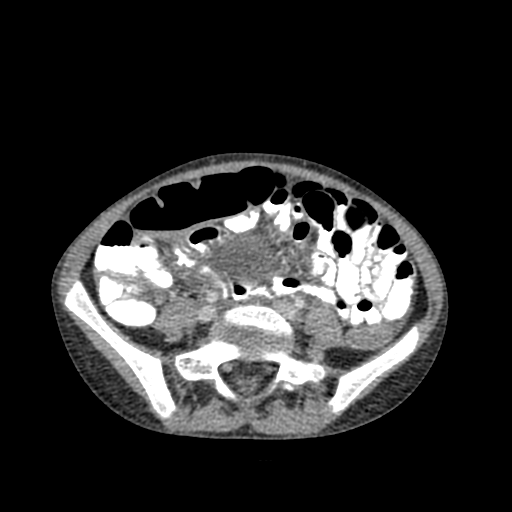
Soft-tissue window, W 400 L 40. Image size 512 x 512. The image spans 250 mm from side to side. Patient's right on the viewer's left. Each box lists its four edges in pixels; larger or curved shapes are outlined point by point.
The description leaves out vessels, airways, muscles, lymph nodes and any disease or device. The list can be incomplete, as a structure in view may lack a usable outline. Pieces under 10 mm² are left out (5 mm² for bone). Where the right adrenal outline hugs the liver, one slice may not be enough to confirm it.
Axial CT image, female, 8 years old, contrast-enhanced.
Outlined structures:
Small bowel: outline (296, 178) (326, 180) (368, 200) (400, 233) (416, 270) (411, 308) (404, 317) (381, 317) (370, 324) (350, 324) (340, 319) (324, 301) (314, 297) (291, 295) (228, 302) (215, 288) (201, 287) (190, 277) (166, 291) (152, 290) (143, 282) (135, 258) (139, 238) (155, 242) (175, 241) (202, 227) (265, 206); area 59.3 cm². Large bowel at outline (254, 164) (277, 168) (285, 174) (287, 183) (259, 206) (200, 225) (171, 239) (136, 237) (132, 245) (133, 264) (138, 282) (155, 307) (155, 318) (143, 326) (126, 325) (112, 319) (99, 299) (94, 279) (95, 250) (106, 229) (138, 199) (164, 184) (208, 172) (239, 170); left=343, top=320, right=403, bottom=348; left=345, top=206, right=363, bottom=229; area 30.8 cm². The bladder is at left=218, top=233, right=273, bottom=279; area 4.9 cm². Bone: outline (76, 282) (81, 284) (96, 312) (112, 331) (130, 345) (160, 361) (164, 383) (174, 405) (169, 415) (165, 417) (155, 409) (145, 388) (123, 357) (65, 304) (66, 297); outline (214, 341) (233, 345) (239, 354) (231, 359) (223, 361) (217, 366) (217, 372) (221, 380) (234, 395) (233, 397) (227, 397) (222, 394) (218, 390) (216, 381) (213, 378) (201, 377) (191, 380) (185, 378) (176, 365) (177, 356) (197, 350); left=226, top=306, right=290, bottom=333; outline (279, 352) (289, 359) (300, 362) (305, 365) (312, 363) (317, 364) (323, 369) (323, 376) (319, 377) (315, 375) (314, 377) (316, 381) (308, 379) (299, 384) (282, 379) (276, 381) (276, 376) (281, 365) (281, 362) (266, 358) (266, 354) (274, 354); outline (414, 327) (416, 328) (418, 337) (413, 350) (403, 359) (377, 375) (342, 409) (335, 411) (330, 401) (336, 393) (340, 378) (385, 353). Body surface (skin): outline (229, 153) (290, 156) (339, 172) (394, 209) (421, 235) (433, 252) (447, 292) (443, 339) (421, 382) (384, 415) (341, 433) (306, 439) (243, 440) (170, 435) (136, 425) (112, 411) (91, 391) (75, 368) (60, 335) (52, 304) (52, 279) (65, 250) (95, 218) (140, 187) (188, 162).